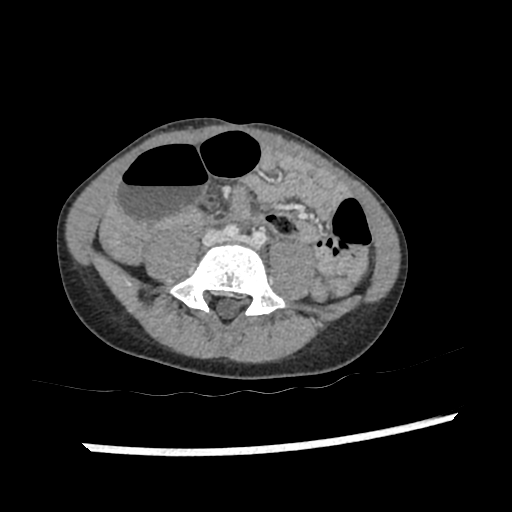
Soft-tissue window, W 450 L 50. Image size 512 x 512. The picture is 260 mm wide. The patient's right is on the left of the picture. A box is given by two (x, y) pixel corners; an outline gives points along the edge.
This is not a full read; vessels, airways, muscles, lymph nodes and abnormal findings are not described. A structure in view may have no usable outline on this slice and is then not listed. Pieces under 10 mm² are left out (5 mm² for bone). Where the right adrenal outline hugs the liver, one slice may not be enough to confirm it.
Transverse CT slice, 5-year-old female, contrast-enhanced.
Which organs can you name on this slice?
Large intestine and small intestine.
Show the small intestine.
Outline (228, 129) (245, 130) (313, 162) (337, 176) (353, 193) (342, 197) (325, 221) (311, 207) (291, 197) (254, 205) (250, 209) (247, 228) (234, 220) (219, 228) (209, 226) (200, 237) (176, 228) (149, 233) (119, 210) (112, 198) (114, 184) (126, 165) (143, 150) (162, 142) (195, 142); (296, 219)-(319, 243); (314, 247)-(369, 284).
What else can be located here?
Large intestine: (99, 201)-(150, 265); (250, 212)-(299, 237); (309, 275)-(355, 302); outline (351, 195) (355, 196) (361, 202) (366, 212) (372, 233) (372, 243) (366, 247) (360, 246) (342, 257) (332, 259) (325, 246) (319, 249) (313, 244) (319, 237) (324, 237) (330, 233) (329, 225) (334, 209) (341, 200)
Bones: outline (226, 245) (246, 248) (259, 257) (267, 283) (283, 300) (283, 307) (277, 307) (269, 313) (246, 315) (245, 312) (253, 300) (250, 294) (223, 289) (205, 289) (202, 297) (209, 310) (206, 312) (190, 307) (171, 293) (174, 286) (194, 273) (209, 250)
Skin surface: outline (195, 118) (216, 120) (236, 129) (265, 124) (292, 132) (357, 175) (384, 201) (396, 218) (407, 250) (403, 289) (380, 335) (349, 364) (328, 373) (277, 379) (238, 380) (203, 375) (120, 351) (96, 336) (74, 311) (64, 289) (57, 252) (58, 221) (66, 201) (92, 173) (146, 134) (166, 124)